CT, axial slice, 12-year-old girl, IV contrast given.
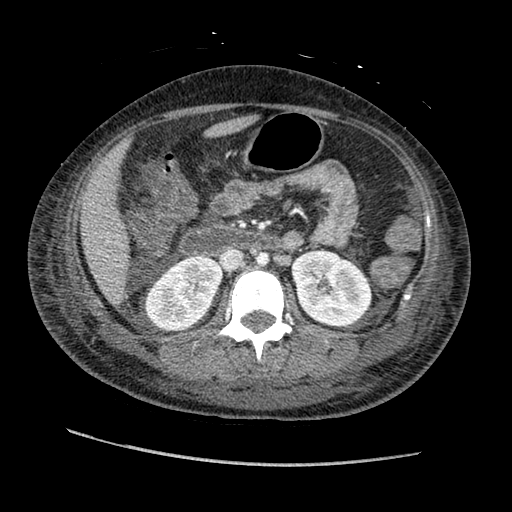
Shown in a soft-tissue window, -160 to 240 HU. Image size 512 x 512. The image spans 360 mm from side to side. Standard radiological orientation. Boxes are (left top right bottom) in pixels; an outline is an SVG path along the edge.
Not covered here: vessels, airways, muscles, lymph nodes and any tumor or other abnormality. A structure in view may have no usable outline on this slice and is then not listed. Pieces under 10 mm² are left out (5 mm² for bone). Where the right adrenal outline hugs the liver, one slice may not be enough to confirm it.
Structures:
| Label | Position |
|---|---|
| Liver | outline M128 135L130 140L119 173L117 206L129 241V255L124 298L116 306L105 296L92 273L82 249L78 224L82 197L92 170L118 140Z; outline M251 114H257L258 117L248 126L239 131L218 136L204 137L205 132L210 127L216 124Z; 30.9 cm² |
| Large intestine | outline M158 151H166L175 156L197 195L199 212L193 219L175 229L171 245L163 255L152 256L134 245L124 209L134 192L138 163Z; (368 214 421 289); 38.6 cm² |
| Right kidney | outline M190 257L210 258L221 268V279L211 303L205 313L186 328L172 330L158 327L152 322L146 310L148 294L168 269Z; 19.8 cm² |
| Duodenum | (180 227 281 256); 10.2 cm² |
| Small intestine | outline M328 159L337 160L346 168L357 193L355 221L342 248L317 249L310 245V235L328 207L325 197L313 189L297 190L265 199L240 213L221 219L209 215L210 203L233 180L272 181Z; (281 231 302 250); 29.3 cm² |
| Spinal canal | (242 310 271 332) |
| Stomach | outline M290 111L308 114L322 128L321 143L313 158L297 169L284 172L250 164L247 157L248 148L261 124L271 116Z; 17.6 cm² |
| Left kidney | outline M312 251H327L348 260L367 280L371 292L369 302L359 318L352 323L343 326L324 324L311 317L300 304L292 276V264L301 255Z; 22.5 cm² |
| Bones | outline M256 270L273 275L279 282L283 294V309L280 321L287 324L291 329L288 332L285 331L278 340H266L259 357L256 355L253 342L249 338L237 341L232 336L221 333L232 318L231 293L237 281L244 273Z with a hole M255 305L267 308L273 314L272 322L261 334L257 335L244 328L240 322L241 316Z |
| Skin surface | outline M236 64H261L304 72L346 88L369 101L425 147L444 172L459 202L469 240L471 272L467 297L457 325L439 355L415 382L394 397L363 411L314 421H277L223 419L156 407L107 385L76 364L51 336L34 303L28 277L30 227L46 186L68 155L104 121L155 88L194 72Z |